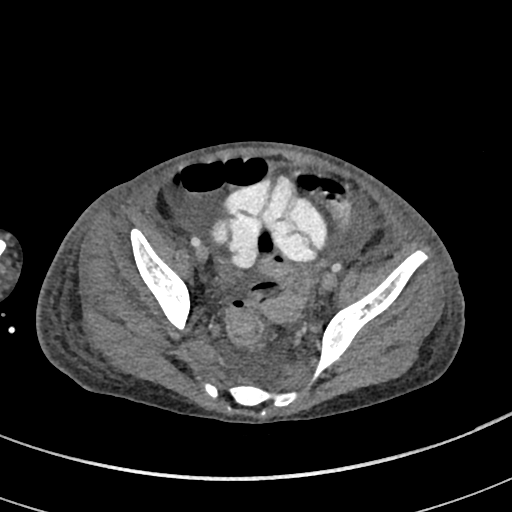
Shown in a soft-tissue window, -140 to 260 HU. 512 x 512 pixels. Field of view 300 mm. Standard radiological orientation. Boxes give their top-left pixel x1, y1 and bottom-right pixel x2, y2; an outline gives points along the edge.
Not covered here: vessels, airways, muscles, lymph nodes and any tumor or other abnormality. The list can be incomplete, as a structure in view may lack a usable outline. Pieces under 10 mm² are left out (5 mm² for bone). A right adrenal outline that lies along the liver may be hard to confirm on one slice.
Pediatric CT, axial slice, female aged 10, contrast given.
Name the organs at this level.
Large bowel, small bowel, gonad and rectum.
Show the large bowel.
Outline [240, 156, 262, 157, 269, 163, 269, 170, 256, 183, 241, 187, 229, 185, 209, 194, 187, 193, 174, 184, 176, 172, 184, 165]; outline [262, 229, 269, 233, 275, 247, 283, 256, 291, 262, 311, 265, 319, 279, 308, 310, 301, 319, 290, 325, 278, 325, 268, 321, 245, 296, 246, 290, 252, 284, 264, 279, 255, 267, 258, 258, 258, 235]; outline [299, 169, 319, 172, 342, 180, 348, 184, 351, 190, 352, 209, 351, 216, 345, 227, 342, 227, 336, 221, 332, 220, 321, 205, 297, 190, 294, 183, 294, 172].
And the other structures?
- Small bowel: outline [282, 174, 291, 179, 294, 189, 312, 202, 323, 216, 327, 238, 322, 250, 309, 262, 294, 261, 278, 249, 273, 236, 262, 227, 256, 237, 257, 256, 253, 266, 247, 269, 236, 265, 221, 251, 212, 235, 212, 227, 224, 199, 237, 188, 253, 186]
- Gonad: x1=213 y1=257 x2=242 y2=284
- Rectum: x1=225 y1=298 x2=264 y2=348
- Bone: x1=1 y1=240 x2=5 y2=253; outline [133, 229, 141, 232, 156, 255, 178, 276, 187, 289, 189, 309, 184, 326, 181, 329, 168, 319, 139, 272, 131, 243, 131, 231]; x1=206 y1=384 x2=217 y2=397; x1=226 y1=406 x2=232 y2=412; outline [240, 386, 254, 387, 268, 394, 273, 392, 277, 394, 293, 393, 295, 394, 295, 397, 286, 405, 281, 406, 275, 405, 274, 400, 270, 397, 253, 405, 248, 405, 237, 401, 230, 390, 232, 388]; x1=261 y1=410 x2=265 y2=416; outline [417, 251, 423, 252, 427, 257, 412, 272, 394, 300, 366, 322, 339, 357, 315, 376, 321, 357, 323, 335, 333, 317, 373, 291, 402, 262]
- Body surface (skin): x1=0 y1=230 x2=22 y2=299; outline [242, 141, 296, 144, 336, 156, 381, 181, 427, 221, 456, 268, 465, 307, 461, 342, 440, 377, 400, 397, 340, 415, 305, 421, 242, 424, 183, 415, 90, 391, 47, 358, 36, 332, 38, 296, 60, 244, 80, 215, 111, 188, 157, 164, 203, 148]